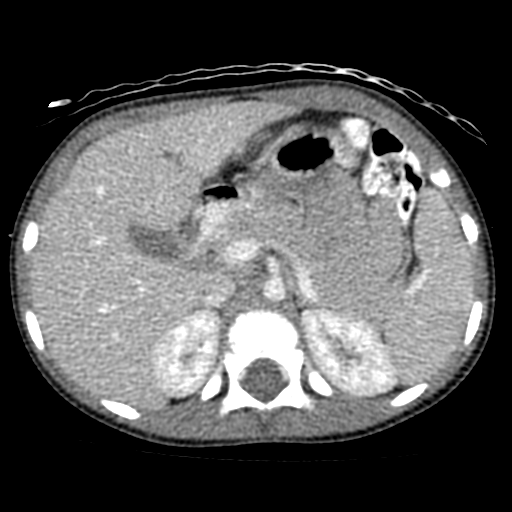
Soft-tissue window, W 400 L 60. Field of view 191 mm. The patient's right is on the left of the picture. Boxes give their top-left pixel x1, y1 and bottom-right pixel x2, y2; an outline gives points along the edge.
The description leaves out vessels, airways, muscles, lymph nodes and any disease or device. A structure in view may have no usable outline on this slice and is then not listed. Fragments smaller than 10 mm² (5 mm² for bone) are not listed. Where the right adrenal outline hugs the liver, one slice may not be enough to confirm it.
CT, axial slice, 2-year-old boy, IV and oral contrast given.
Outlined structures:
| Label | Position |
|---|---|
| Liver | outline [242, 100, 287, 104, 299, 111, 265, 125, 244, 139, 219, 169, 188, 194, 167, 227, 139, 221, 128, 221, 122, 227, 125, 242, 141, 257, 166, 266, 232, 278, 235, 290, 219, 305, 201, 304, 183, 313, 153, 340, 148, 365, 154, 386, 169, 401, 162, 409, 142, 409, 85, 389, 52, 356, 34, 312, 31, 261, 48, 202, 77, 158, 99, 138, 145, 122] |
| Gallbladder | x1=124 y1=223 x2=180 y2=265 |
| Right kidney | outline [199, 308, 216, 310, 219, 316, 215, 365, 206, 381, 195, 392, 180, 398, 168, 397, 160, 391, 152, 378, 152, 346, 177, 319] |
| Duodenum | outline [215, 182, 240, 185, 243, 188, 245, 198, 215, 226, 196, 257, 193, 260, 184, 259, 172, 235, 172, 222, 184, 203, 196, 190] |
| Pancreas | outline [252, 200, 291, 209, 320, 238, 334, 267, 350, 278, 387, 282, 409, 276, 410, 283, 403, 299, 379, 328, 353, 314, 327, 307, 301, 259, 272, 237, 262, 241, 250, 236, 237, 237, 223, 250, 222, 257, 227, 264, 252, 263, 259, 266, 254, 277, 235, 278, 199, 270, 196, 260, 212, 232, 232, 211] |
| Spinal canal | x1=242 y1=358 x2=286 y2=400 |
| Small intestine | outline [334, 166, 355, 178, 363, 196, 382, 196, 393, 202, 397, 222, 409, 233, 411, 250, 409, 266, 400, 277, 370, 280, 340, 270, 332, 261, 324, 239, 295, 208, 278, 201, 247, 197, 246, 182, 252, 174, 270, 172, 306, 181] |
| Stomach | outline [303, 120, 318, 121, 340, 132, 344, 140, 344, 153, 337, 163, 308, 178, 290, 177, 270, 169, 260, 172, 253, 172, 250, 169, 251, 160, 280, 132, 291, 124] |
| Left kidney | outline [307, 308, 336, 310, 372, 326, 387, 347, 397, 373, 397, 384, 384, 393, 370, 397, 353, 395, 333, 385, 317, 368, 306, 346, 300, 314] |
| Large intestine | outline [350, 116, 365, 118, 393, 131, 419, 161, 424, 184, 406, 225, 400, 223, 392, 198, 379, 194, 367, 195, 356, 175, 340, 166, 346, 154, 346, 141, 339, 122] |
| Spleen | outline [427, 186, 443, 197, 463, 233, 473, 263, 473, 292, 465, 327, 449, 358, 426, 380, 406, 385, 396, 367, 385, 332, 406, 303, 418, 270, 413, 226, 422, 192] |
| Bones | x1=23 y1=222 x2=38 y2=251; x1=26 y1=311 x2=43 y2=349; x1=101 y1=399 x2=139 y2=419; x1=201 y1=367 x2=221 y2=400; outline [261, 310, 279, 314, 296, 331, 295, 348, 303, 353, 304, 358, 299, 371, 299, 383, 311, 406, 280, 405, 269, 409, 242, 406, 221, 413, 222, 402, 230, 385, 223, 363, 224, 355, 232, 351, 228, 341, 230, 328, 240, 314] with a hole [257, 357, 275, 360, 290, 379, 290, 383, 267, 404, 253, 398, 237, 381, 243, 369]; x1=309 y1=371 x2=332 y2=395; x1=391 y1=383 x2=426 y2=406; x1=430 y1=169 x2=450 y2=187; x1=460 y1=214 x2=477 y2=244; x1=464 y1=301 x2=482 y2=344 |
| Skin surface | outline [294, 75, 345, 78, 387, 92, 405, 104, 435, 134, 460, 167, 485, 218, 495, 271, 493, 318, 479, 358, 451, 392, 426, 410, 383, 431, 344, 442, 187, 449, 142, 441, 96, 421, 70, 404, 46, 381, 31, 359, 15, 320, 9, 283, 9, 249, 16, 216, 32, 180, 68, 131, 102, 106, 151, 92] |